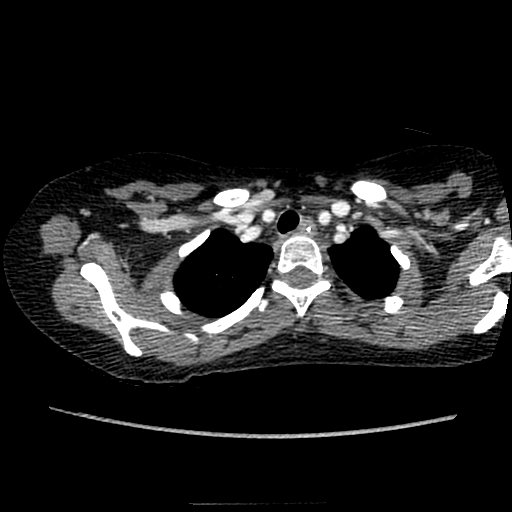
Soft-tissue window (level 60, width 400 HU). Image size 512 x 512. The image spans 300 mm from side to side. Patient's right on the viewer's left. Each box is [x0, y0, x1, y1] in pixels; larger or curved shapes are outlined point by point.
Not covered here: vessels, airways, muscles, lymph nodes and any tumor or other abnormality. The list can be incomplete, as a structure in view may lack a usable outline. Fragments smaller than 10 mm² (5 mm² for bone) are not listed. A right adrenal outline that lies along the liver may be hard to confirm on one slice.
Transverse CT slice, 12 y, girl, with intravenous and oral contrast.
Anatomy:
Right lung: outline 216,230 227,231 243,244 268,246 271,258 263,278 249,296 229,312 214,316 191,309 180,298 174,280 187,258; [278, 212, 291, 232]. The spinal canal is at outline 297,267 307,268 313,274 313,281 308,286 303,288 296,288 289,283 287,278 288,274 291,270. The esophagus is at [299, 220, 317, 237]. The left lung is at outline 364,227 370,228 388,246 389,253 397,263 395,282 391,290 380,297 364,297 355,291 339,275 330,256 330,249 333,246 345,243 354,232. Skeleton: outline 88,263 94,263 103,270 111,286 115,301 120,309 133,318 148,322 156,322 164,327 164,329 161,330 137,325 128,330 128,335 131,341 140,350 138,355 133,355 125,349 122,337 117,327 104,311 97,289 82,275 81,269; [162, 292, 179, 313]; outline 206,231 209,232 208,236 198,246 185,255 181,255 179,253 183,245 190,242; outline 260,288 262,290 261,298 265,302 265,305 262,309 260,309 257,306 254,307 242,319 222,331 216,333 211,333 204,328 207,324 230,314 242,306 252,294; outline 236,189 244,190 247,193 247,197 243,204 231,208 224,208 215,201 215,198 219,193 225,190; outline 277,280 284,282 292,288 301,290 323,281 328,282 329,286 327,289 319,293 309,303 302,314 299,314 295,306 287,297 273,289 272,285; outline 295,236 302,236 308,238 317,245 321,258 321,271 319,273 315,273 301,263 297,264 288,271 281,271 278,268 282,246 287,240; outline 361,181 378,184 385,193 384,197 373,204 368,203 360,198 354,192 353,187 357,182; [385, 296, 401, 313]; [391, 246, 409, 268]; outline 498,238 502,238 510,246 510,271 503,271 497,273 485,281 477,284 472,284 470,282 469,277 470,274 490,256 494,243; outline 500,292 503,293 507,298 507,303 503,314 486,330 481,332 475,331 475,326 492,308 494,299. The outer skin contour is at outline 426,144 455,144 482,152 495,167 503,197 510,209 510,304 489,354 468,365 376,367 316,363 214,373 177,385 125,381 89,365 47,337 19,308 1,274 1,242 36,193 52,180 91,164 134,152 168,152 223,166 301,169 353,164.